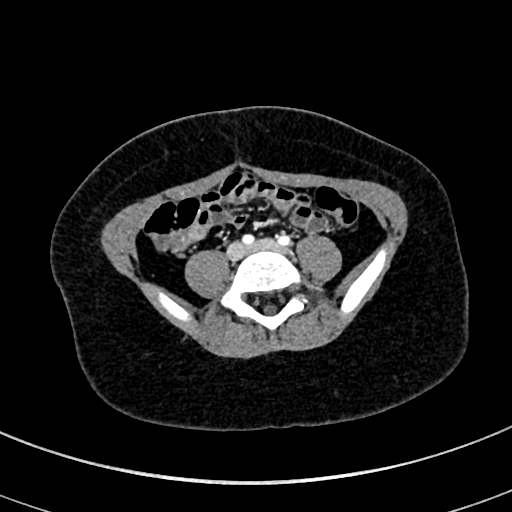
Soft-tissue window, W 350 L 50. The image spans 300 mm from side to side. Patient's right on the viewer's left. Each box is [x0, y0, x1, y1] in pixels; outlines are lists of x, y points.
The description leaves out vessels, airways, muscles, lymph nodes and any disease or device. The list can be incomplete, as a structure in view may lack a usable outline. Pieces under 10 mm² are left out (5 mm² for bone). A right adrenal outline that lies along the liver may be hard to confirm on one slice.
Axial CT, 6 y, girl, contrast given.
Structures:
Large bowel: [142, 196, 200, 254]; [313, 185, 359, 227]
Small bowel: outline 234,170 247,170 268,182 296,192 308,193 313,209 322,212 329,220 328,227 318,233 305,232 281,216 272,203 260,195 242,204 224,205 233,216 249,214 241,228 238,229 231,223 220,223 214,225 205,238 191,242 189,230 200,212 201,194 217,188
Bone: outline 161,293 168,297 187,313 186,319 181,319 175,316 163,305 160,300; outline 264,252 280,254 295,269 298,281 280,288 244,291 239,295 240,299 259,314 267,317 278,314 292,299 303,304 302,309 291,313 272,329 249,316 239,316 221,301 231,288 242,262 253,254; outline 381,251 384,252 384,261 379,273 356,306 350,311 345,312 342,309 342,303 350,286 363,273
Body surface (skin): outline 247,106 300,108 335,118 409,153 444,188 467,273 470,327 467,347 460,362 433,388 388,411 345,423 266,431 198,431 155,425 129,417 106,404 88,384 76,357 70,322 50,265 52,233 60,212 90,172 136,135 183,116